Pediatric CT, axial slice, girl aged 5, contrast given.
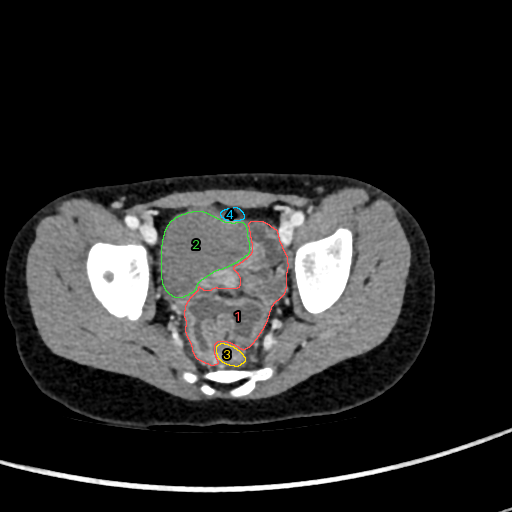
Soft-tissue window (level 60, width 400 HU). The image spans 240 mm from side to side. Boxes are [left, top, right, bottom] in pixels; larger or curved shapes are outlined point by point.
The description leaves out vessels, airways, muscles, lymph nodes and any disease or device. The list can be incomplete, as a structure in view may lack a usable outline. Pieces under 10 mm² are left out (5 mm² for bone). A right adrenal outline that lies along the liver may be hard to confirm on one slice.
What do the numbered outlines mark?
1: large intestine
2: urinary bladder
3: rectum
4: small intestine
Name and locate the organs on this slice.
- Small intestine: [220, 207, 244, 220]
- Large intestine: outline 250,221 263,221 277,230 288,263 285,292 271,307 263,329 249,347 243,350 229,342 218,341 214,345 218,363 210,365 197,359 192,351 185,332 185,305 199,286 204,290 239,286 240,278 233,267 252,251
- Urinary bladder: outline 192,211 203,211 225,222 243,222 250,248 248,254 237,262 202,279 193,292 183,297 174,297 162,284 162,239 171,220
- Rectum: [216, 343, 245, 366]
- Uterus and cervix: [200, 269, 238, 287]
- Skeleton: outline 97,243 133,244 144,248 148,266 148,287 141,314 137,319 131,320 127,316 118,317 112,314 96,297 87,273 87,260 91,248; [184, 373, 195, 382]; outline 265,368 271,369 271,375 266,379 256,380 252,390 244,395 233,395 232,391 248,382 251,379 249,376 241,377 239,379 229,382 216,381 206,377 206,375 210,372 216,372 219,370 256,372; outline 340,228 351,233 352,253 348,277 339,297 323,311 312,313 305,308 299,294 295,274 296,253 303,245 326,238
- Outer skin contour: outline 239,172 329,174 354,178 385,192 412,215 429,248 435,300 425,343 405,374 378,397 341,413 245,426 117,427 86,419 42,393 20,359 0,301 1,268 25,222 52,200 75,190 163,177